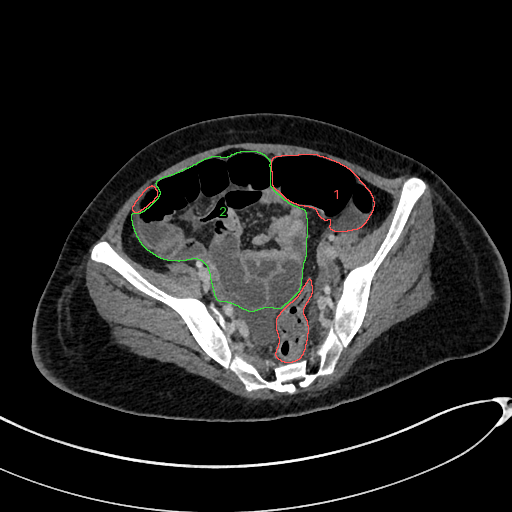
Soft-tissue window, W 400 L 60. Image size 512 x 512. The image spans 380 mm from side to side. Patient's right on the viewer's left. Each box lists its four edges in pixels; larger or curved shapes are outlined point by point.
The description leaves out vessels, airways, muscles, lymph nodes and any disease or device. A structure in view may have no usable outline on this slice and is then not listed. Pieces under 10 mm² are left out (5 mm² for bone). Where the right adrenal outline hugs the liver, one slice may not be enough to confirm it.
Pediatric CT, axial slice, female, 15 years old, with contrast.
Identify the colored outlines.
1: large intestine
2: small intestine
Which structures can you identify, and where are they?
| Organ or tissue | Where |
|---|---|
| Small intestine | outline (240, 151) (264, 154) (270, 161) (270, 185) (285, 200) (306, 212) (306, 256) (301, 285) (281, 308) (264, 307) (248, 311) (217, 300) (208, 268) (201, 260) (178, 261) (156, 256) (141, 244) (132, 225) (131, 214) (143, 211) (158, 197) (157, 180) (205, 158) (226, 157) |
| Large intestine | outline (151, 185) (154, 186) (157, 190) (157, 196) (146, 207) (138, 212) (134, 212) (132, 210) (132, 206) (135, 201) (142, 192); outline (298, 154) (317, 154) (329, 158) (346, 166) (359, 178) (374, 201) (373, 210) (361, 227) (334, 231) (329, 227) (330, 220) (321, 218) (314, 208) (289, 201) (273, 187) (272, 158); outline (309, 278) (312, 285) (312, 293) (303, 309) (308, 325) (305, 349) (299, 359) (292, 362) (284, 362) (278, 359) (275, 355) (279, 342) (276, 330) (276, 318) (298, 295) |
| Bones | outline (412, 178) (421, 180) (425, 187) (414, 202) (397, 239) (374, 272) (361, 325) (348, 343) (341, 345) (341, 352) (330, 373) (317, 375) (304, 387) (300, 385) (305, 379) (303, 376) (283, 380) (282, 385) (293, 385) (295, 389) (292, 392) (268, 387) (248, 390) (229, 364) (225, 367) (203, 350) (173, 308) (138, 289) (111, 266) (91, 257) (94, 247) (105, 242) (159, 290) (172, 297) (200, 301) (227, 341) (230, 364) (238, 357) (253, 367) (266, 382) (277, 379) (276, 368) (303, 361) (305, 373) (315, 375) (322, 360) (319, 351) (330, 329) (342, 342) (336, 329) (336, 308) (344, 282) (352, 270) (374, 258) (392, 224) (404, 184) |
| Skin surface | outline (243, 114) (286, 114) (326, 122) (412, 158) (434, 172) (481, 223) (510, 274) (510, 318) (497, 341) (480, 353) (446, 361) (361, 399) (323, 411) (270, 421) (188, 421) (133, 415) (77, 397) (50, 382) (37, 367) (32, 354) (34, 316) (66, 239) (82, 213) (107, 182) (152, 142) (192, 124) |